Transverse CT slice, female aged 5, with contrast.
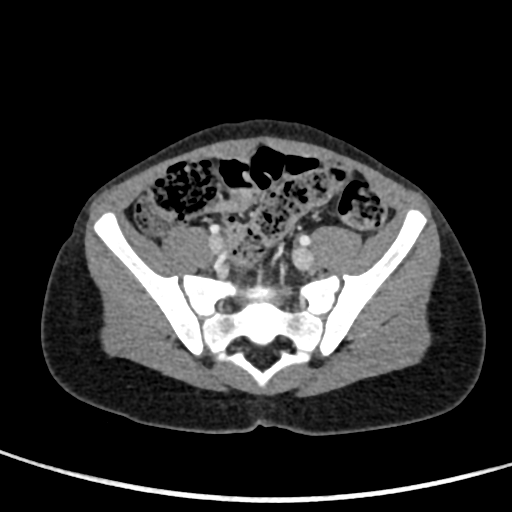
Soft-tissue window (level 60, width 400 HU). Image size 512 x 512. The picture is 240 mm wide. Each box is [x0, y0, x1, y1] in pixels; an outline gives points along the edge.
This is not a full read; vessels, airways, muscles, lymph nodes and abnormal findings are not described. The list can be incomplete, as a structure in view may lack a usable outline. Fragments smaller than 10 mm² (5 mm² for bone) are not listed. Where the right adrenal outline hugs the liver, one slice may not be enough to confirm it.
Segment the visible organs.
- Small intestine: outline 261,143 291,154 318,157 323,160 323,163 305,174 282,179 248,209 231,211 222,203 224,178 218,159 225,156 246,159
- Large intestine: outline 188,158 205,158 215,165 221,179 219,204 238,218 238,226 252,216 260,202 278,185 292,178 307,176 335,160 355,168 369,180 386,203 388,215 380,227 359,231 339,218 330,200 298,219 292,230 265,257 236,267 226,250 231,229 213,212 197,215 159,238 146,235 136,224 133,210 136,200 165,168
- Bones: outline 106,213 114,215 126,242 153,272 162,277 177,276 177,284 199,324 202,342 202,350 199,354 193,353 178,337 155,300 94,229 95,223; outline 410,210 417,210 426,219 415,241 327,355 322,353 318,342 307,353 307,360 280,368 261,385 241,366 228,359 220,359 221,353 212,351 205,341 204,322 214,315 200,315 192,307 184,288 185,275 232,285 235,293 219,298 213,305 215,314 226,316 258,303 259,298 248,296 257,287 270,292 263,301 282,312 299,314 309,306 301,289 311,282 335,276 339,285 333,294 331,307 317,315 322,324 321,339 327,318 344,286 343,276 362,274 379,261 398,236 with a hole 278,333 289,336 299,351 296,355 283,353 263,373 240,353 230,357 223,353 228,342 238,335 266,343
- Skin surface: outline 248,119 288,120 319,128 401,174 437,206 471,266 485,322 485,352 480,373 469,393 456,406 423,421 350,434 309,436 277,429 206,434 144,425 97,409 71,395 53,377 41,345 43,301 56,256 87,200 124,170 181,138 209,126